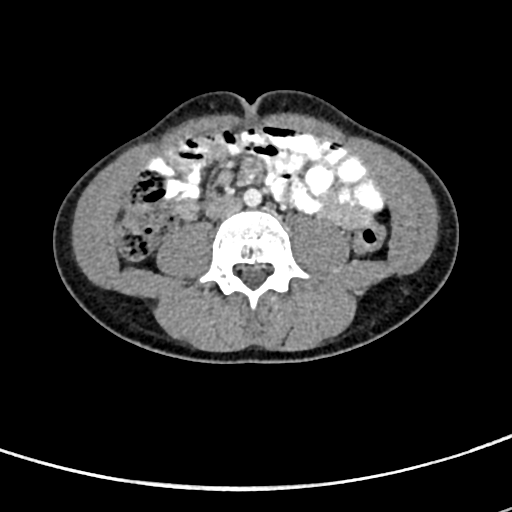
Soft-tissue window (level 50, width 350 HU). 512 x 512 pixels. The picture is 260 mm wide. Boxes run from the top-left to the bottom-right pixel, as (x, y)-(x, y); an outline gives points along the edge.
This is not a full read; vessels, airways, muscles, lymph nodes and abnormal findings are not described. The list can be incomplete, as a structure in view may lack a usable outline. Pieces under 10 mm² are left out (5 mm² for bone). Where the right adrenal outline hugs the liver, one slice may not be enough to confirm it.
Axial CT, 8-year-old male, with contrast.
Outlined structures:
Large intestine: outline (145, 169) (158, 172) (165, 179) (166, 192) (163, 198) (173, 202) (173, 221) (171, 228) (154, 250) (141, 260) (129, 261) (120, 255) (116, 247) (116, 217) (129, 182) (138, 172); (353, 223)-(385, 254); 12.4 cm². Small intestine: outline (249, 124) (294, 128) (341, 143) (364, 163) (375, 178) (384, 200) (382, 210) (362, 227) (344, 229) (328, 219) (278, 202) (267, 188) (254, 183) (257, 175) (253, 172) (244, 181) (237, 181) (240, 163) (232, 159) (218, 159) (200, 168) (198, 198) (204, 200) (220, 172) (229, 169) (234, 176) (223, 186) (225, 193) (210, 202) (198, 219) (175, 225) (176, 203) (166, 197) (168, 180) (150, 168) (149, 163) (187, 136); 38.5 cm². Bones at outline (249, 211) (269, 214) (279, 222) (288, 235) (293, 260) (308, 276) (291, 277) (288, 288) (283, 292) (267, 289) (257, 298) (253, 308) (245, 293) (236, 290) (225, 294) (216, 281) (200, 281) (210, 269) (213, 243) (222, 223) (235, 214) with a hole (255, 260) (270, 262) (275, 269) (252, 291) (232, 273) (231, 267) (238, 262) (253, 263). Skin surface: outline (283, 89) (299, 90) (322, 98) (360, 123) (408, 148) (438, 175) (453, 201) (458, 223) (455, 261) (439, 291) (416, 314) (382, 337) (344, 353) (295, 363) (220, 364) (178, 359) (134, 345) (97, 323) (66, 289) (54, 258) (54, 224) (72, 186) (104, 155) (193, 96) (211, 91) (255, 96).